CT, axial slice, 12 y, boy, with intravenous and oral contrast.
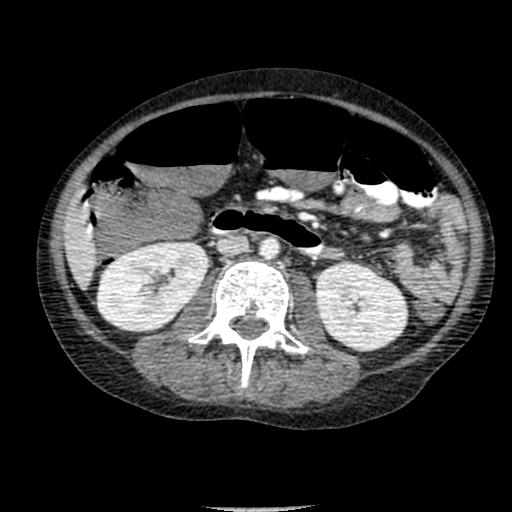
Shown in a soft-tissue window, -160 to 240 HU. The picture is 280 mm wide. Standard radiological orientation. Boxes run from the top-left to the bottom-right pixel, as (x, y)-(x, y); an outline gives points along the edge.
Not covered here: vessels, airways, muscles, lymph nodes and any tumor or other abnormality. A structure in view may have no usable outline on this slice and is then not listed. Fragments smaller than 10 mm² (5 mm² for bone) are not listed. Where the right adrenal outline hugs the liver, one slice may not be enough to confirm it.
Structures:
Liver: (64, 187)-(95, 290)
Duodenum: outline (225, 207) (237, 209) (253, 208) (262, 212) (272, 212) (281, 217) (293, 218) (319, 235) (322, 241) (321, 250) (316, 254) (307, 253) (270, 233) (219, 233) (213, 229) (210, 223) (215, 214)
Small intestine: outline (357, 117) (418, 142) (455, 186) (465, 210) (469, 249) (466, 272) (451, 304) (434, 298) (415, 299) (397, 277) (391, 260) (390, 248) (396, 242) (409, 244) (424, 260) (436, 252) (440, 242) (432, 225) (399, 224) (373, 233) (371, 230) (376, 223) (306, 211) (294, 205) (260, 201) (254, 197) (258, 190) (272, 185) (314, 191) (336, 181) (346, 133) (351, 120)
Large intestine: outline (253, 96) (308, 98) (349, 112) (333, 179) (316, 188) (296, 187) (275, 178) (257, 163) (240, 161) (225, 185) (202, 203) (202, 221) (194, 237) (161, 238) (138, 243) (101, 265) (88, 194) (90, 174) (98, 161) (128, 132) (162, 113) (205, 102); (413, 299)-(444, 325)
Right kidney: outline (165, 240) (194, 242) (206, 255) (205, 273) (189, 299) (166, 323) (151, 331) (129, 331) (104, 319) (98, 308) (97, 296) (108, 269) (131, 250)
Left kidney: outline (343, 262) (355, 262) (373, 270) (397, 286) (403, 294) (407, 306) (406, 321) (400, 331) (381, 347) (372, 350) (348, 347) (331, 336) (322, 322) (316, 295) (318, 278) (325, 269)
Bones: outline (243, 262) (258, 262) (280, 273) (288, 292) (284, 329) (307, 348) (303, 353) (288, 351) (279, 340) (272, 347) (258, 346) (253, 353) (245, 385) (242, 384) (242, 355) (236, 343) (225, 343) (217, 333) (203, 343) (191, 340) (204, 331) (216, 315) (215, 293) (219, 282) (229, 268) with a hole (244, 314) (265, 318) (270, 325) (268, 330) (253, 340) (240, 337) (228, 322) (234, 316)
Skin surface: outline (267, 67) (305, 68) (339, 74) (372, 86) (409, 107) (446, 141) (461, 160) (483, 198) (492, 225) (495, 245) (493, 285) (487, 309) (475, 332) (407, 404) (387, 415) (348, 427) (305, 430) (244, 420) (174, 419) (131, 405) (98, 388) (73, 365) (56, 339) (40, 299) (36, 244) (42, 213) (59, 177) (81, 151) (127, 112) (162, 92) (214, 74)